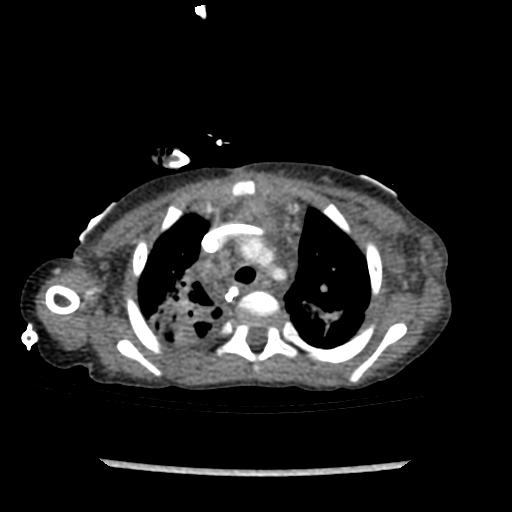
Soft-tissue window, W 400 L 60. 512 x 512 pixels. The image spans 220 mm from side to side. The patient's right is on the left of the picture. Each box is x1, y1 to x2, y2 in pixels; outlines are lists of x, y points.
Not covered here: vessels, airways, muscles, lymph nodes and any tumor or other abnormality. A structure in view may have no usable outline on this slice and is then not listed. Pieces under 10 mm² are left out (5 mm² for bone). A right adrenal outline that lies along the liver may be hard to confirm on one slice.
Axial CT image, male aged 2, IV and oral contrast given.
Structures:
Right lung: outline [186, 216, 197, 216, 207, 225, 199, 242, 197, 257, 180, 274, 177, 275, 174, 269, 171, 271, 173, 276, 172, 289, 162, 289, 163, 297, 155, 305, 155, 309, 146, 314, 140, 304, 139, 291, 140, 281, 148, 259, 161, 236]; x1=194 y1=283 x2=209 y2=303. Esophagus at x1=224 y1=284 x2=239 y2=302. Thymus at outline [249, 196, 257, 196, 262, 199, 269, 208, 276, 228, 275, 239, 272, 238, 263, 227, 253, 222, 244, 219, 233, 219, 241, 204]. Spinal canal: x1=246 y1=326 x2=266 y2=345. Left lung at outline [311, 209, 328, 219, 353, 243, 365, 260, 369, 277, 369, 298, 361, 322, 351, 336, 332, 347, 318, 347, 306, 340, 286, 308, 285, 296, 296, 281, 300, 266, 300, 240, 306, 214] with a hole [303, 299, 329, 311, 343, 308, 344, 315, 324, 336, 323, 323, 317, 318, 311, 320, 300, 307]. Bones at x1=45 y1=285 x2=79 y2=314; outline [121, 340, 129, 341, 142, 356, 159, 371, 159, 374, 154, 373, 136, 359, 124, 355, 117, 348, 117, 345]; outline [129, 300, 131, 300, 134, 303, 145, 324, 155, 337, 158, 344, 157, 352, 144, 345, 136, 335, 131, 324, 128, 312]; x1=133 y1=242 x2=147 y2=275; x1=162 y1=206 x2=181 y2=228; outline [241, 325, 247, 327, 245, 342, 250, 351, 255, 356, 256, 358, 254, 360, 250, 360, 234, 352, 218, 352, 231, 340, 238, 326]; x1=233 y1=181 x2=254 y2=194; x1=240 y1=292 x2=277 y2=314; outline [270, 328, 275, 328, 278, 331, 279, 338, 295, 351, 294, 355, 290, 356, 284, 353, 277, 352, 265, 359, 258, 359, 258, 356, 263, 352, 268, 342, 268, 332]; outline [286, 323, 290, 324, 295, 331, 296, 335, 303, 342, 313, 348, 321, 350, 330, 350, 342, 346, 369, 328, 372, 329, 372, 332, 365, 345, 356, 354, 344, 361, 331, 362, 323, 361, 316, 358, 311, 354, 310, 351, 287, 338, 284, 335, 284, 327]; x1=324 y1=204 x2=348 y2=230; outline [398, 323, 402, 323, 406, 327, 405, 333, 395, 341, 388, 344, 361, 375, 356, 380, 353, 381, 351, 378, 354, 372, 375, 352, 388, 330, 393, 325]; x1=367 y1=245 x2=381 y2=292. Skin surface: outline [256, 162, 323, 164, 376, 180, 439, 237, 447, 258, 449, 315, 437, 338, 416, 359, 392, 377, 357, 391, 312, 393, 286, 388, 148, 391, 100, 383, 90, 376, 85, 367, 58, 367, 38, 352, 34, 326, 22, 314, 22, 292, 35, 270, 55, 258, 70, 256, 99, 215, 116, 200, 150, 180, 178, 171].